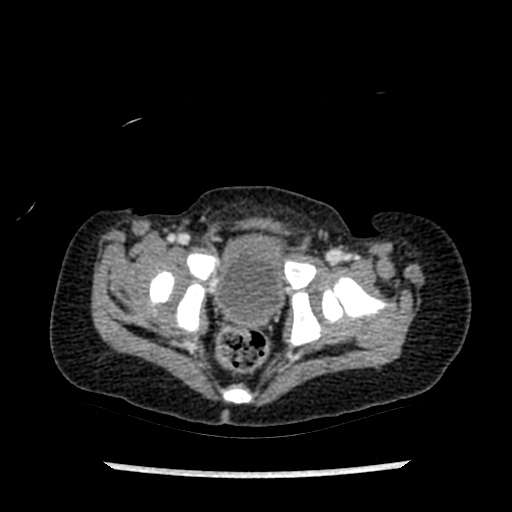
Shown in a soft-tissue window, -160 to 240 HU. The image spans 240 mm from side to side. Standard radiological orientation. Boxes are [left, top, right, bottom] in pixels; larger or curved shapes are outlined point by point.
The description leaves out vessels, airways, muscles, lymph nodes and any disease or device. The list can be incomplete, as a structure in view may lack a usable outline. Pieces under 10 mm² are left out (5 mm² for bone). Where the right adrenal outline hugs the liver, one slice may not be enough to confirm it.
Transverse CT slice, male, 2 years old, with intravenous contrast.
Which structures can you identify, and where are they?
The right femoral head is at [149, 272, 173, 302]. Rectum: [214, 324, 270, 373]. Urinary bladder at outline 256,234 269,236 282,245 280,269 283,301 279,310 271,317 256,323 241,323 221,312 216,303 216,292 227,244 236,238. Left femoral head at [322, 277, 383, 321]. Other bones at [177, 284, 204, 331]; [187, 254, 215, 279]; [224, 389, 250, 402]; [285, 261, 316, 289]; [291, 292, 320, 344]. The skin surface is at outline 237,184 273,186 314,198 331,207 359,231 389,211 416,214 438,225 461,256 471,294 471,313 465,339 441,377 426,391 386,405 294,425 257,429 191,423 86,391 71,383 53,357 49,323 60,266 78,229 89,218 105,210 171,213 185,208 210,190.